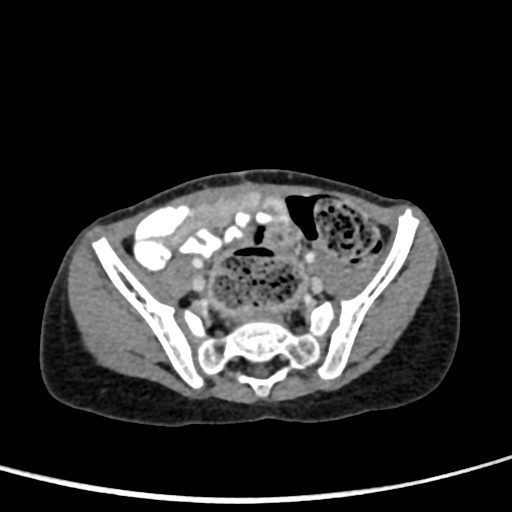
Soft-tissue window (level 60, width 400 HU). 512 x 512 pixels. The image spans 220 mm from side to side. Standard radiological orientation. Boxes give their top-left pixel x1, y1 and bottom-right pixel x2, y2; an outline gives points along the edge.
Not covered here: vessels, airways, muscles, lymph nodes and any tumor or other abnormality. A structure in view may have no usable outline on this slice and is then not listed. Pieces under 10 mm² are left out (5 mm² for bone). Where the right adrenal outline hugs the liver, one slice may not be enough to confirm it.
Axial CT, male, 3 years old, with contrast.
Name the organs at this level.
Small bowel and large bowel.
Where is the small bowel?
Outline [254, 192, 264, 194, 263, 210, 283, 214, 290, 224, 256, 223, 207, 261, 198, 254, 175, 255, 162, 269, 153, 272, 133, 258, 135, 229, 153, 211, 170, 205, 195, 207].
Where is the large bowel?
Outline [308, 191, 331, 192, 367, 214, 381, 235, 383, 248, 379, 256, 369, 265, 355, 268, 299, 239, 291, 246, 290, 252, 304, 268, 307, 285, 293, 307, 281, 312, 247, 311, 231, 316, 219, 313, 208, 292, 210, 273, 217, 256, 257, 225, 291, 226, 286, 214, 267, 210, 263, 204, 271, 196].
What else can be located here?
- Bone: outline [103, 237, 120, 261, 150, 295, 158, 302, 174, 309, 173, 319, 189, 346, 193, 367, 202, 381, 199, 387, 193, 387, 180, 375, 149, 324, 114, 285, 92, 245]; x1=184 y1=310 x2=204 y2=336; outline [256, 322, 277, 324, 295, 337, 309, 334, 318, 345, 317, 358, 309, 365, 298, 368, 293, 367, 291, 359, 281, 352, 263, 360, 253, 360, 237, 354, 228, 358, 221, 369, 215, 373, 207, 373, 204, 370, 198, 360, 198, 349, 205, 341, 227, 337, 242, 326]; x1=239 y1=368 x2=288 y2=394; outline [326, 302, 330, 304, 333, 316, 324, 332, 320, 335, 315, 335, 310, 329, 311, 313, 314, 309]; outline [407, 209, 418, 221, 407, 255, 395, 275, 376, 296, 364, 314, 340, 373, 335, 377, 325, 379, 321, 377, 318, 370, 326, 360, 332, 334, 340, 324, 341, 303, 359, 295, 380, 270, 392, 248, 399, 218]
- Body surface (skin): outline [262, 168, 290, 170, 343, 182, 407, 201, 424, 213, 449, 259, 460, 310, 457, 346, 440, 383, 426, 396, 402, 407, 312, 424, 261, 421, 221, 426, 156, 427, 107, 419, 59, 401, 42, 377, 39, 338, 48, 292, 76, 237, 102, 216, 183, 182, 211, 174]